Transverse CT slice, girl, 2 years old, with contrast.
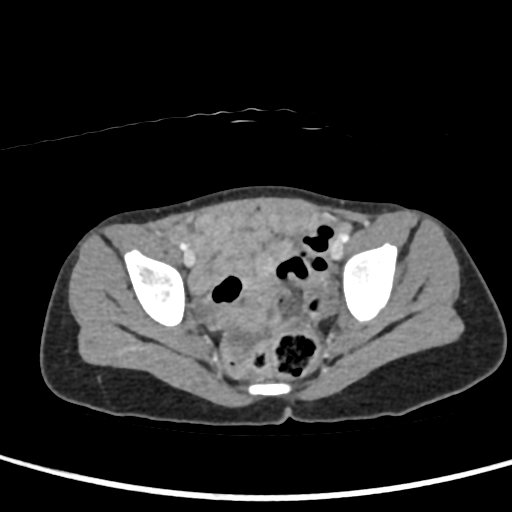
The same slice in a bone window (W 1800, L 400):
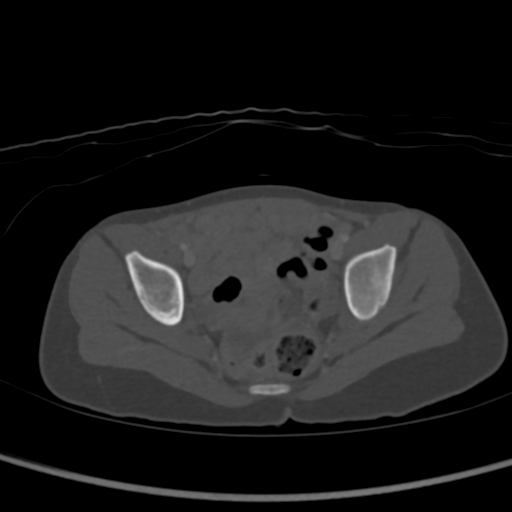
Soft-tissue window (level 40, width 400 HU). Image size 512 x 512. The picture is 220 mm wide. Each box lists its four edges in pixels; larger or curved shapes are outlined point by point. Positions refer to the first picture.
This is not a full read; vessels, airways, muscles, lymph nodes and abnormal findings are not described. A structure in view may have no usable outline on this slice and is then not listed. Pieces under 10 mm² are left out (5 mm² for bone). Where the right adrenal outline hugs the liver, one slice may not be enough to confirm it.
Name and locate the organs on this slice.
Small intestine: outline (264, 209) (320, 212) (347, 222) (351, 229) (340, 233) (333, 224) (320, 222) (311, 231) (301, 233) (293, 242) (291, 253) (273, 267) (273, 278) (281, 287) (273, 299) (273, 313) (281, 327) (202, 325) (194, 312) (187, 281) (196, 263) (196, 254) (185, 241) (175, 245) (169, 237) (169, 230) (178, 222) (197, 216)
Large intestine: outline (320, 224) (330, 224) (335, 229) (329, 254) (336, 262) (339, 272) (340, 310) (335, 316) (324, 317) (314, 328) (290, 327) (276, 314) (276, 298) (283, 287) (275, 277) (275, 268) (292, 255) (294, 244) (303, 234) (311, 233)
Rectum: outline (234, 328) (311, 330) (321, 339) (319, 359) (311, 372) (299, 379) (265, 375) (246, 379) (233, 378) (224, 369) (220, 356) (220, 341) (226, 330)
Skeleton: outline (132, 250) (137, 250) (148, 258) (172, 267) (179, 274) (183, 285) (184, 308) (182, 317) (177, 324) (167, 326) (160, 323) (142, 306) (135, 292) (124, 257); left=249, top=384, right=289, bottom=394; outline (386, 243) (396, 248) (389, 296) (385, 304) (372, 318) (361, 321) (352, 314) (347, 306) (343, 287) (344, 269) (348, 261) (355, 255) (381, 247)
Outer skin contour: outline (258, 185) (287, 186) (338, 198) (396, 204) (419, 210) (442, 222) (457, 236) (473, 259) (509, 330) (510, 347) (503, 360) (472, 387) (421, 409) (398, 416) (340, 423) (287, 423) (260, 427) (171, 423) (111, 415) (76, 405) (57, 395) (42, 374) (41, 334) (57, 276) (83, 236) (100, 222) (123, 212)